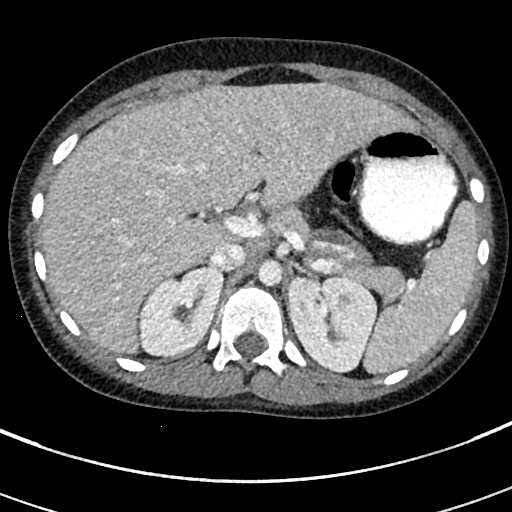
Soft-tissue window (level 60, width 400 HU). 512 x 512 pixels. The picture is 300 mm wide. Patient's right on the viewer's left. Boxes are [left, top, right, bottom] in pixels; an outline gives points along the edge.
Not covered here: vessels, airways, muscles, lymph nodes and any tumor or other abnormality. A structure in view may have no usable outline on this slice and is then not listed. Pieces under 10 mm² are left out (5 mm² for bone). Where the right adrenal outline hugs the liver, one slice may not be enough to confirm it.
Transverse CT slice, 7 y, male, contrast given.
Structures:
[{"structure": "spinal canal", "location": ["[233, 331, 266, 356]"]},
{"structure": "liver", "location": ["outline 308,82 337,84 377,98 410,118 417,127 389,127 370,135 335,160 309,193 298,201 273,200 258,190 252,190 229,208 191,212 191,217 221,226 243,238 266,235 270,246 263,253 249,255 240,243 222,243 198,264 159,281 144,296 138,308 135,328 139,349 135,353 116,353 97,343 58,299 48,275 42,246 42,219 48,190 72,149 90,131 116,116 207,86"]},
{"structure": "spleen", "location": ["outline 462,200 471,203 477,227 475,266 463,303 440,338 421,357 395,371 368,373 362,361 381,310 401,302 418,282 429,255 444,240 452,214"]},
{"structure": "stomach", "location": ["outline 394,129 416,131 435,142 449,158 459,179 457,197 440,231 414,245 398,245 381,238 364,224 359,214 361,147 375,136"]},
{"structure": "pancreas", "location": ["outline 279,209 294,209 299,211 305,217 310,227 309,236 305,242 301,236 292,228 286,229 279,233 274,232 268,228 264,221 265,217", "outline 342,266 395,266 400,269 405,277 407,284 404,291 398,297 387,303 382,299 376,290 349,275 340,273 339,270"]},
{"structure": "small intestine", "location": ["[303, 227, 375, 275]"]},
{"structure": "large intestine", "location": ["[327, 157, 357, 207]"]},
{"structure": "left adrenal gland", "location": ["[288, 261, 320, 279]"]},
{"structure": "right kidney", "location": ["outline 203,266 217,268 223,274 217,303 205,334 195,345 175,355 148,354 142,347 138,324 138,314 145,298 164,280 174,278 178,281 184,274"]},
{"structure": "left kidney", "location": ["outline 296,276 317,281 348,277 364,286 373,296 375,318 361,357 351,371 336,372 323,367 300,343 288,304 288,284"]},
{"structure": "bones", "location": ["[32, 193, 43, 218]", "[34, 252, 46, 279]", "outline 74,134 76,135 77,139 71,150 63,159 57,163 54,163 54,154 59,146", "[60, 311, 79, 335]", "[117, 358, 144, 371]", "outline 243,288 262,290 272,297 279,308 283,342 277,358 285,366 279,373 268,365 262,365 253,360 261,355 269,345 267,339 257,330 247,329 237,334 232,342 240,358 229,359 220,370 214,367 214,360 222,341 220,339 214,347 208,348 212,330 221,334 226,304 232,295", "[284, 341, 305, 365]", "[384, 370, 407, 384]", "[449, 310, 465, 334]", "[470, 179, 483, 201]", "[477, 240, 488, 263]"]},
{"structure": "skin surface", "location": ["outline 217,36 330,40 372,48 393,56 420,71 440,88 462,112 485,147 510,211 510,264 491,320 476,348 447,381 423,398 386,413 343,419 299,419 237,411 179,411 147,407 113,399 81,384 51,359 36,338 16,290 8,248 10,199 27,151 45,125 82,88 112,66 158,46"]}]